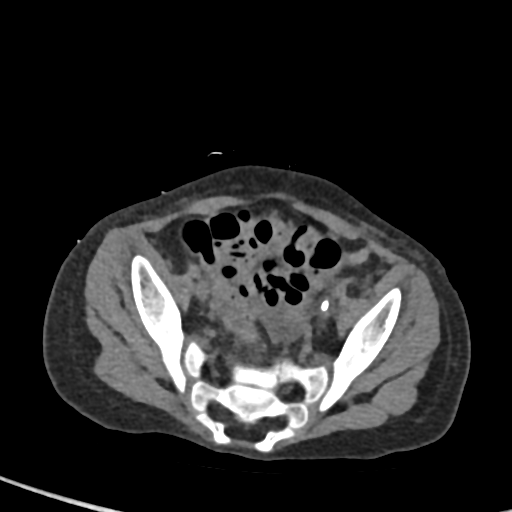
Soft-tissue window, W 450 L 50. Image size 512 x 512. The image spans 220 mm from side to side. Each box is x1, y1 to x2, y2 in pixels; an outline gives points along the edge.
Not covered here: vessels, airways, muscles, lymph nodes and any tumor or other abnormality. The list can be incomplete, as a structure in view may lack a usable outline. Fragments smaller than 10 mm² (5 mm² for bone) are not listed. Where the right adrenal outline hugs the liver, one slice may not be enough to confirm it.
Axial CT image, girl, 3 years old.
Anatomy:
Large intestine at outline [189, 219, 207, 223, 214, 256, 220, 264, 231, 265, 239, 272, 280, 269, 302, 273, 311, 284, 311, 292, 304, 307, 298, 311, 276, 312, 263, 317, 253, 317, 238, 311, 219, 313, 214, 305, 209, 280, 201, 267, 201, 259, 189, 253, 180, 236, 181, 225]. The small intestine is at outline [244, 207, 255, 212, 279, 210, 294, 220, 335, 233, 344, 251, 339, 275, 327, 287, 315, 292, 310, 278, 299, 270, 278, 266, 269, 271, 261, 268, 240, 270, 231, 262, 219, 261, 209, 218, 226, 210]. Rectum: x1=222 y1=314 x2=259 y2=344. The bones are at outline [136, 256, 141, 256, 148, 261, 166, 287, 179, 312, 183, 335, 179, 357, 180, 367, 185, 378, 183, 391, 176, 385, 163, 360, 160, 347, 146, 329, 136, 306, 131, 280, 132, 262]; x1=185 y1=343 x2=203 y2=376; outline [282, 363, 300, 370, 322, 367, 326, 372, 327, 380, 323, 391, 315, 400, 306, 403, 305, 422, 299, 427, 293, 427, 292, 435, 277, 440, 269, 450, 261, 450, 255, 445, 263, 441, 269, 432, 281, 432, 289, 426, 286, 416, 263, 415, 250, 421, 245, 420, 211, 398, 202, 412, 212, 422, 220, 423, 224, 435, 229, 439, 224, 443, 216, 441, 213, 432, 197, 418, 202, 412, 192, 404, 193, 386, 197, 382, 203, 382, 218, 390, 225, 390, 238, 383, 235, 379, 236, 368, 264, 372] with a hole [294, 379, 298, 379, 306, 387, 307, 398, 303, 402, 283, 404, 274, 395, 274, 391, 280, 383]; outline [394, 288, 399, 290, 400, 304, 387, 339, 376, 356, 349, 383, 343, 393, 330, 406, 321, 410, 320, 404, 333, 381, 334, 362, 348, 336, 360, 319]. The skin surface is at outline [243, 165, 286, 168, 328, 180, 416, 240, 440, 263, 465, 312, 470, 361, 455, 416, 438, 438, 415, 449, 373, 459, 259, 461, 213, 451, 168, 435, 130, 433, 105, 427, 74, 409, 57, 392, 44, 362, 43, 324, 52, 286, 73, 247, 97, 222, 119, 209, 212, 172].